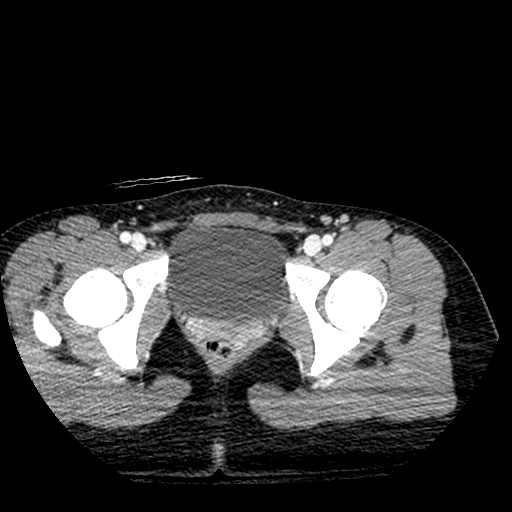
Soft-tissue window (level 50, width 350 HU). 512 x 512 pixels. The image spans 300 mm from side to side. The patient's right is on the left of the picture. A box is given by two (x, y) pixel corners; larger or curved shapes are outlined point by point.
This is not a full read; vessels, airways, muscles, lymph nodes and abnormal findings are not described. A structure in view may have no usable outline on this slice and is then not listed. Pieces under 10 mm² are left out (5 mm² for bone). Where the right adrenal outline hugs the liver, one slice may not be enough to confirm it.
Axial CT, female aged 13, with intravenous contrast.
On this slice:
Urinary bladder: outline (197, 228) (247, 230) (278, 240) (284, 248) (284, 310) (239, 321) (191, 315) (172, 307) (168, 292) (171, 243) (176, 234)
Rectum: (200, 336)-(238, 361)
Right femoral head: outline (35, 308) (43, 311) (48, 322) (59, 333) (61, 341) (58, 346) (50, 347) (36, 336) (33, 326) (32, 315) (32, 311); outline (93, 269) (103, 269) (113, 273) (121, 281) (126, 292) (124, 312) (113, 322) (98, 327) (86, 326) (76, 322) (62, 306) (64, 295) (73, 283) (81, 275)
Left femoral head: outline (348, 271) (362, 272) (372, 276) (381, 283) (386, 292) (386, 302) (379, 317) (361, 335) (337, 327) (328, 317) (324, 307) (324, 301) (331, 283)
Other bones: outline (163, 255) (168, 258) (167, 275) (163, 281) (162, 289) (160, 289) (161, 283) (154, 286) (143, 309) (136, 336) (137, 363) (134, 368) (122, 369) (108, 355) (97, 336) (98, 332) (104, 326) (116, 321) (124, 313) (129, 313) (133, 307) (134, 297) (123, 279) (123, 272); outline (288, 262) (309, 266) (329, 274) (328, 281) (316, 296) (315, 308) (326, 323) (331, 322) (340, 330) (359, 337) (359, 342) (347, 354) (339, 357) (316, 376) (309, 374) (315, 354) (313, 335) (306, 313) (297, 296) (290, 290) (286, 278) (286, 264)
Outer skin contour: outline (207, 184) (256, 186) (303, 201) (382, 210) (436, 232) (467, 263) (495, 323) (497, 340) (484, 371) (455, 416) (427, 446) (401, 466) (378, 477) (307, 482) (141, 483) (95, 455) (48, 406) (20, 356) (8, 322) (0, 277) (3, 232) (29, 216) (55, 208) (146, 199)